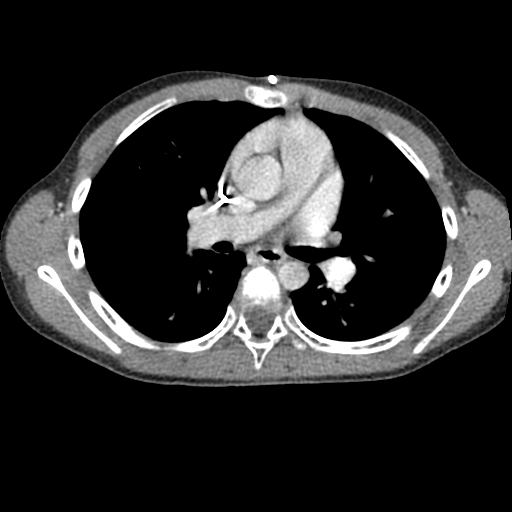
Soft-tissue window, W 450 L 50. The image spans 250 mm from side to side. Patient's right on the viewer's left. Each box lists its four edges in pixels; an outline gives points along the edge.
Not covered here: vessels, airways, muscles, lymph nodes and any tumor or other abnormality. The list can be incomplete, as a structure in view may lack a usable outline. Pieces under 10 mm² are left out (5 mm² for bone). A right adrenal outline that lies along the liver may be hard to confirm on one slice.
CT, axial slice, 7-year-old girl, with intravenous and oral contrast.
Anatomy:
Right lung: outline (192, 100) (240, 100) (263, 108) (276, 108) (279, 112) (243, 135) (227, 158) (213, 196) (187, 212) (186, 242) (189, 250) (208, 249) (217, 242) (227, 241) (245, 255) (246, 264) (222, 319) (199, 337) (163, 342) (130, 325) (94, 285) (85, 266) (79, 236) (79, 213) (94, 176) (113, 150) (155, 115). The heart is at outline (290, 116) (298, 116) (315, 126) (335, 152) (343, 182) (337, 217) (321, 235) (296, 245) (232, 239) (224, 232) (216, 211) (216, 192) (226, 157) (246, 133) (268, 121). Spinal canal at left=246, top=307, right=273, bottom=333. The esophagus is at left=248, top=246, right=281, bottom=264. The left lung is at outline (310, 108) (347, 116) (380, 133) (422, 176) (441, 212) (445, 249) (428, 293) (401, 322) (365, 339) (332, 339) (314, 332) (301, 321) (292, 302) (292, 292) (308, 281) (309, 265) (317, 259) (320, 250) (335, 248) (342, 240) (342, 234) (334, 225) (342, 202) (344, 176) (327, 134) (305, 114) (305, 110) with a hole (331, 255) (349, 256) (356, 264) (356, 274) (341, 294) (334, 294) (324, 286) (325, 280) (317, 266) (319, 261). Bones: outline (41, 266) (50, 266) (56, 272) (62, 285) (75, 304) (94, 326) (118, 347) (118, 352) (113, 351) (82, 321) (68, 300) (58, 290) (39, 276) (38, 269); left=68, top=238, right=83, bottom=267; left=72, top=179, right=89, bottom=211; outline (91, 293) (94, 293) (100, 297) (125, 322) (129, 328) (150, 347) (141, 347) (126, 341) (118, 335) (105, 322) (92, 305) (90, 300); outline (169, 98) (172, 98) (175, 101) (173, 104) (153, 114) (123, 139) (119, 141) (118, 140) (121, 133) (134, 120) (156, 104); outline (229, 308) (232, 309) (235, 315) (235, 319) (232, 326) (206, 350) (183, 351) (179, 349) (180, 345) (200, 338) (216, 328) (225, 317); outline (278, 317) (281, 319) (286, 332) (274, 342) (265, 354) (265, 361) (260, 367) (257, 368) (254, 363) (254, 355) (252, 351) (245, 342) (234, 332) (234, 328) (238, 320) (242, 318) (250, 332) (250, 340) (255, 343) (263, 343) (269, 340) (268, 333) (274, 321); left=242, top=267, right=279, bottom=298; left=246, top=86, right=286, bottom=107; outline (291, 308) (299, 321) (307, 329) (318, 336) (329, 340) (339, 342) (360, 342) (403, 327) (407, 329) (407, 334) (394, 345) (371, 353) (332, 353) (323, 351) (313, 347) (297, 335) (284, 320) (287, 311); outline (389, 134) (400, 139) (413, 151) (427, 170) (427, 176) (424, 175) (392, 141) (389, 137); outline (481, 260) (487, 260) (489, 262) (490, 267) (487, 274) (476, 282) (465, 293) (445, 324) (420, 351) (416, 352) (414, 350) (417, 345) (429, 335) (448, 314) (464, 288) (475, 265); left=433, top=267, right=451, bottom=295; left=442, top=208, right=457, bottom=237. Skin surface at outline (189, 70) (355, 82) (391, 94) (426, 116) (458, 156) (500, 193) (510, 209) (510, 301) (496, 325) (469, 343) (398, 377) (344, 383) (236, 387) (167, 385) (131, 379) (61, 347) (31, 328) (1, 289) (1, 221) (18, 199) (61, 159) (83, 126) (101, 107) (142, 82).